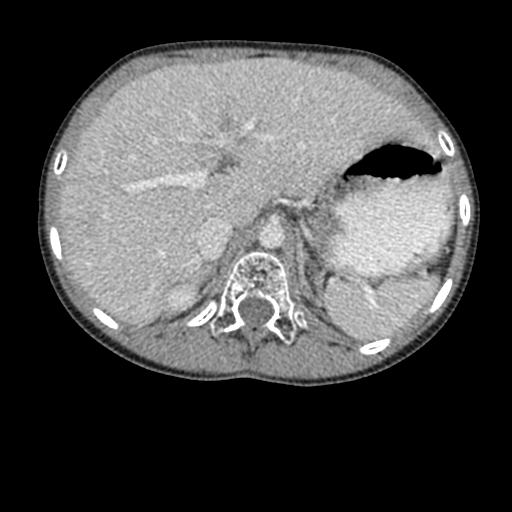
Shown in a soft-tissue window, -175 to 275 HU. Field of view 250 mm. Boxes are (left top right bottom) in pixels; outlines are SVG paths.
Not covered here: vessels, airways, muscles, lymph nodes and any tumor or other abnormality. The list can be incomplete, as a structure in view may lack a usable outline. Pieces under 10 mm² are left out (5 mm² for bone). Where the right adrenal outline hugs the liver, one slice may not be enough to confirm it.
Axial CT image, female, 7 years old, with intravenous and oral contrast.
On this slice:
[{"structure": "liver", "location": ["outline M248 58L298 60L358 76L401 103L421 123L441 153L402 135H387L372 141L310 194L304 197L281 195L263 204L210 267L165 289L161 312L156 318L144 324L123 321L82 290L70 275L64 259L58 205L74 151L99 107L123 84L170 66Z"], "area": "about 130.6 cm² on this slice"},
{"structure": "spinal canal", "location": ["(239 297 272 325)"]},
{"structure": "stomach", "location": ["outline M386 140L419 146L441 162L453 197V224L443 247L426 267L406 275L360 278L322 259L308 230L296 217L294 208L300 200L321 192L363 153Z"], "area": "about 37.6 cm² on this slice"},
{"structure": "left adrenal gland", "location": ["outline M299 245L302 246L309 257L316 264L322 275L323 304L320 303L319 308L305 295L300 284L297 270V254Z with a hole M307 272L310 274L317 288L320 298L319 302L317 301L309 287L306 274Z"], "area": "about 2.3 cm² on this slice"},
{"structure": "spleen", "location": ["outline M423 273L435 274L436 287L405 323L387 335L372 339L354 336L337 325L326 310L327 283L337 276L360 284L373 285Z"], "area": "about 12.2 cm² on this slice"},
{"structure": "skeleton", "location": ["(50 228 61 258)", "(54 150 68 174)", "(93 308 117 328)", "outline M254 252L274 255L285 266L287 294L295 308V322L289 337L281 338L266 325L274 314L273 304L256 291L248 293L238 304L237 310L243 321L239 327L217 332L214 329L213 315L200 325H189L188 323L210 302H214L216 306L220 303L227 285L228 273L236 268L238 260Z", "(360 338 389 354)", "(429 279 452 311)", "(438 132 454 155)", "(459 195 470 224)"]},
{"structure": "outer skin contour", "location": ["outline M191 40L302 42L371 52L405 71L450 121L466 150L477 186V245L469 278L455 309L437 333L415 352L377 373L327 385L297 386L256 379H186L146 369L117 355L84 331L65 309L48 277L38 237L40 176L50 144L76 100L118 59L148 46Z"]}]